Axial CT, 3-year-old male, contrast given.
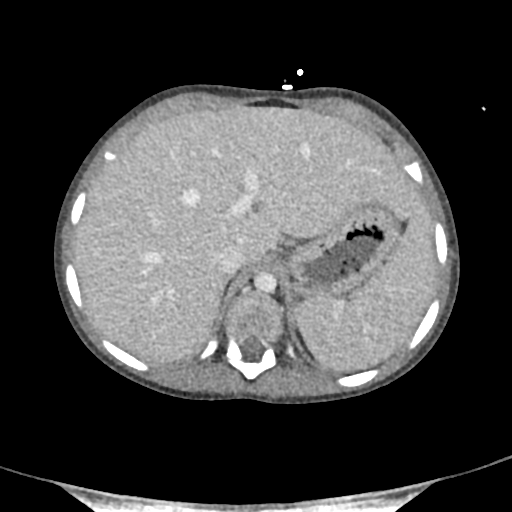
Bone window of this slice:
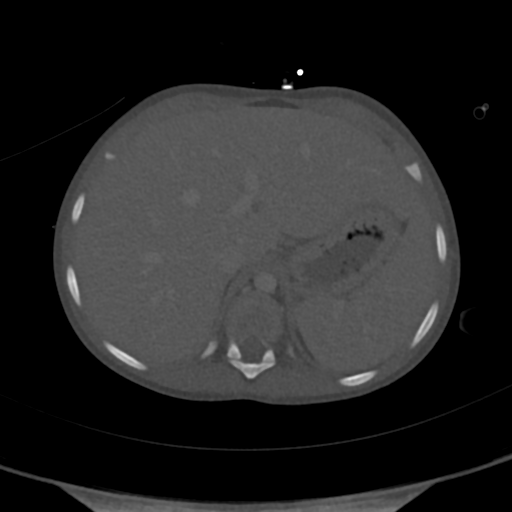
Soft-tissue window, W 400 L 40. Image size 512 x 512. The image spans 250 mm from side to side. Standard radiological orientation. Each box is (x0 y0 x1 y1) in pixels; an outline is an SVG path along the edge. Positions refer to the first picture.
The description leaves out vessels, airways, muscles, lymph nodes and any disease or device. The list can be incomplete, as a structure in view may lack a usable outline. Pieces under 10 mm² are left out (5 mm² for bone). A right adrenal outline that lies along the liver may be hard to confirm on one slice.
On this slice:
Vertebral canal at (240 333 265 358). Liver at outline M245 107L314 111L350 122L389 151L411 177L424 202L407 221H399L382 203L368 202L319 235L302 237L281 233L274 245L226 279L219 309L205 344L182 361L164 366L150 365L108 342L95 328L84 307L75 256L86 195L114 158L143 130L163 118L194 111Z. Spleen: outline M423 204L428 207L433 221L439 282L413 336L399 351L364 369L351 372L328 369L314 356L298 332L292 319L293 306L306 299L344 300L350 297L392 255L413 215Z. Stomach: outline M371 203L386 207L400 226L401 233L391 254L369 278L347 295H299L292 282L288 261L291 250L328 233L361 206Z. The bone is at (66 267 80 303); (72 195 84 221); (105 152 114 159); outline M106 343L138 360L144 365V368L137 369L123 362L106 348Z; (204 342 215 355); outline M231 342H234L236 344L239 349L241 359L244 362L258 363L262 359L266 351L271 350L274 356V363L254 377H247L230 362L227 353Z; (340 371 375 385); (406 163 421 180); outline M434 303L437 305V314L433 323L424 336L417 343L412 345V339L417 329L428 310Z; (436 226 446 261). The body surface (skin) is at outline M188 84H221L273 91H302L320 86L343 88L372 98L411 133L431 163L449 202L459 248V281L451 314L441 334L406 373L372 391L318 403L186 399L161 393L121 375L82 342L66 314L54 274V234L64 197L86 155L119 118L154 94Z.